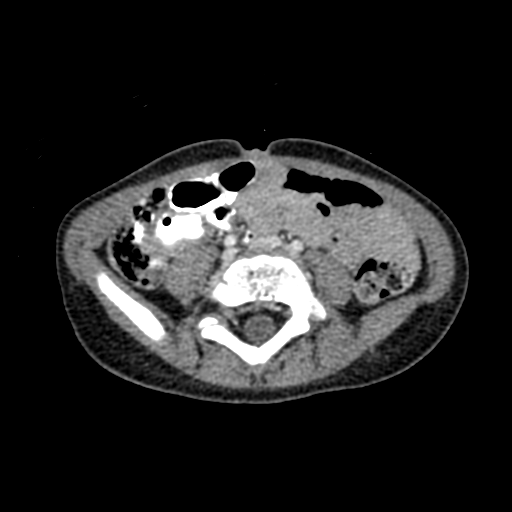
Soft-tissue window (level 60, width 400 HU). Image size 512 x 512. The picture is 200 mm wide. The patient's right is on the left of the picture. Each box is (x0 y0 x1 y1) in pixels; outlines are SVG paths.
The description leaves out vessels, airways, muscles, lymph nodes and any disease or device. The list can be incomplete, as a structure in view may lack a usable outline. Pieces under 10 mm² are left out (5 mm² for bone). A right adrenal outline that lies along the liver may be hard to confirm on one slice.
CT, axial slice, male under 2 years old, IV and oral contrast given.
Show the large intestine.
Outline M162 184L166 186L167 192L155 218L153 234L166 251L167 264L161 282L155 288L148 290L127 281L110 266L106 257L105 243L132 205L155 185Z; (353 256 416 305).
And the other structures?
Small intestine: outline M238 160L352 178L375 188L398 208L411 225L420 247L419 271L394 257L374 254L362 257L350 269L286 232L261 235L245 244L238 231L227 232L214 227L206 228V242L183 247L170 257L154 233L162 204L168 196V182L203 178Z
Bones: outline M101 273L105 274L122 291L151 312L163 329L164 334L160 339L155 340L145 334L100 289L97 277Z; outline M263 254L290 259L305 277L325 316L322 318L311 313L307 318L309 328L305 332L292 336L265 362L250 364L227 346L203 337L198 325L206 317L215 318L238 340L258 348L283 327L291 318L292 311L282 301L255 299L227 306L212 295L218 283L227 282L223 274L231 264L242 258Z
Skin surface: outline M293 138L331 144L368 160L419 190L451 220L465 248L468 280L461 307L437 345L405 371L383 381L270 404H228L181 397L122 379L95 362L72 329L58 283L56 239L69 211L94 192L188 144L226 140L255 147Z